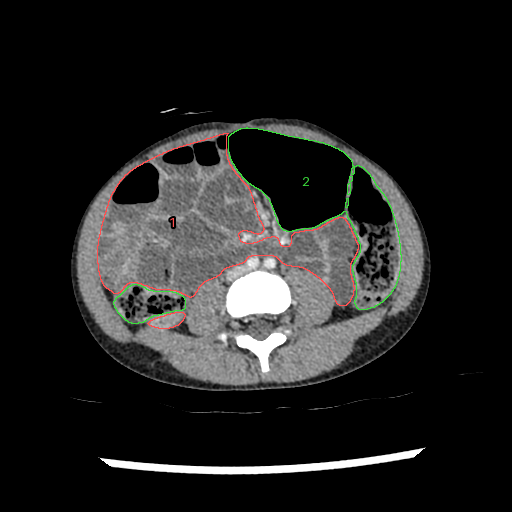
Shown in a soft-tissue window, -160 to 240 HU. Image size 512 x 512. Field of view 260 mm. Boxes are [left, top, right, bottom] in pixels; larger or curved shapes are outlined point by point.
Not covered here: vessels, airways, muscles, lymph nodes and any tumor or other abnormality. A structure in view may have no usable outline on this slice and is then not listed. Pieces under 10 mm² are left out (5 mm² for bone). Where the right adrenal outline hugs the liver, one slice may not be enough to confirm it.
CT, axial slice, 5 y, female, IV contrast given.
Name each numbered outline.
1: small intestine
2: large intestine
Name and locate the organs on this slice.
The small intestine is at outline 223,133 228,133 226,154 229,163 248,186 264,228 258,234 241,231 238,234 241,241 252,243 275,236 281,245 288,246 294,232 316,229 335,218 345,218 358,244 350,264 354,290 346,305 337,304 330,289 314,274 302,267 286,265 272,255 252,255 242,263 225,268 216,277 205,281 191,297 175,290 155,289 136,282 128,283 118,293 103,285 97,263 98,238 108,201 119,181 136,166 163,152; outline 174,312 183,312 185,314 183,320 178,325 169,328 158,328 151,326 147,323 154,318; about 61.1 cm² on this slice. Large intestine at outline 132,284 138,284 154,291 176,292 184,297 185,308 154,315 143,322 128,322 117,312 113,301; outline 246,127 331,145 343,151 354,166 359,165 370,174 391,207 400,243 399,276 395,287 382,302 367,309 358,309 354,303 356,283 352,265 360,244 345,211 312,228 286,231 280,227 269,200 241,176 230,159 228,136; about 41.6 cm² on this slice. The skeleton is at outline 251,272 267,272 272,276 276,276 284,283 291,300 282,312 249,313 239,317 234,317 229,313 226,307 226,297 230,287 237,279; outline 272,333 281,333 286,337 286,339 270,351 267,357 269,369 266,372 263,372 261,369 259,358 248,348 240,347 236,342 236,337 240,335 248,335 256,340 261,341. The outer skin contour is at outline 257,119 297,120 316,126 379,167 396,182 414,208 428,245 429,281 421,309 407,332 383,354 353,371 310,385 219,391 182,387 146,377 108,354 94,338 80,313 72,285 71,259 81,218 94,196 152,145 200,123 237,125.